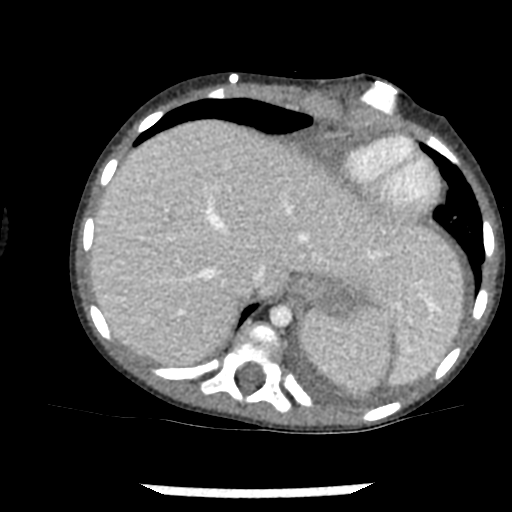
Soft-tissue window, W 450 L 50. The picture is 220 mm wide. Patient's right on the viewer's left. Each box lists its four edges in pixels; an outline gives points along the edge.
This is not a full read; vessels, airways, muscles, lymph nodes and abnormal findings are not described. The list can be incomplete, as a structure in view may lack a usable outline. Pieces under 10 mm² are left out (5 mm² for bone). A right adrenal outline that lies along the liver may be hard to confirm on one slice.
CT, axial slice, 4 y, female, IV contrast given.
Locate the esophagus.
At left=280, top=270, right=312, bottom=296.
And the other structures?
- Spinal canal: left=235, top=362, right=264, bottom=395
- Right lung: outline (235, 99) (253, 100) (303, 114) (310, 118) (310, 123) (290, 131) (266, 131) (248, 123) (239, 123) (222, 117) (198, 117) (181, 121) (139, 140) (143, 133) (169, 112) (186, 104) (200, 100)
- Left lung: outline (428, 149) (442, 156) (461, 173) (475, 200) (481, 220) (481, 243) (483, 246) (483, 259) (479, 264) (477, 274) (470, 261) (470, 255) (449, 228) (457, 226) (455, 222) (459, 215) (454, 213) (447, 224) (435, 217) (436, 209) (446, 205) (450, 186) (440, 171) (440, 166) (427, 151)
- Heart: outline (388, 134) (405, 134) (411, 138) (431, 161) (440, 179) (440, 193) (435, 204) (424, 216) (409, 224) (394, 222) (381, 214) (334, 165) (335, 158) (349, 146)
- Liver: outline (197, 120) (220, 120) (304, 150) (336, 170) (385, 219) (401, 226) (426, 226) (449, 241) (459, 254) (465, 271) (465, 312) (457, 339) (432, 370) (410, 383) (389, 385) (396, 343) (394, 319) (389, 308) (343, 279) (297, 268) (284, 275) (272, 296) (251, 295) (245, 298) (226, 344) (199, 363) (181, 367) (159, 365) (140, 357) (122, 343) (100, 310) (91, 278) (92, 243) (100, 202) (121, 164) (139, 145) (165, 130)
- Spleen: outline (369, 307) (383, 309) (391, 315) (394, 329) (391, 360) (375, 387) (363, 394) (350, 395) (312, 362) (300, 342) (298, 321) (310, 310) (346, 318)
- Stomach: outline (316, 273) (341, 280) (358, 288) (379, 301) (387, 309) (378, 306) (365, 306) (350, 315) (341, 317) (315, 307) (307, 299) (306, 294)
- Skeleton: left=83, top=218, right=94, bottom=250; left=90, top=306, right=109, bottom=338; left=101, top=159, right=117, bottom=185; left=138, top=112, right=162, bottom=131; outline (213, 360) (217, 360) (217, 367) (205, 371) (192, 378) (168, 379) (158, 375) (155, 372) (155, 370) (161, 368) (195, 367) (206, 364); outline (244, 344) (250, 344) (254, 348) (263, 349) (267, 353) (267, 359) (278, 366) (280, 370) (278, 386) (290, 405) (286, 411) (278, 410) (265, 400) (256, 402) (246, 400) (248, 396) (260, 389) (265, 383) (266, 374) (263, 366) (257, 361) (245, 361) (235, 369) (233, 380) (241, 394) (242, 398) (240, 400) (226, 391) (205, 393) (202, 390) (202, 384) (212, 379) (221, 371) (226, 356); left=209, top=88, right=223, bottom=97; left=284, top=374, right=311, bottom=406; left=364, top=402, right=399, bottom=420; outline (431, 136) (444, 145) (457, 161) (452, 161) (429, 145) (427, 142); left=435, top=348, right=459, bottom=378; left=473, top=290, right=487, bottom=318; left=483, top=221, right=494, bottom=256
- Outer skin contour: outline (220, 73) (290, 78) (369, 75) (384, 79) (445, 120) (480, 169) (493, 199) (507, 253) (497, 307) (485, 334) (456, 376) (402, 419) (358, 432) (300, 434) (271, 431) (195, 413) (167, 403) (131, 381) (105, 359) (87, 335) (72, 296) (69, 253) (76, 211) (94, 165) (118, 131) (149, 101) (188, 80)